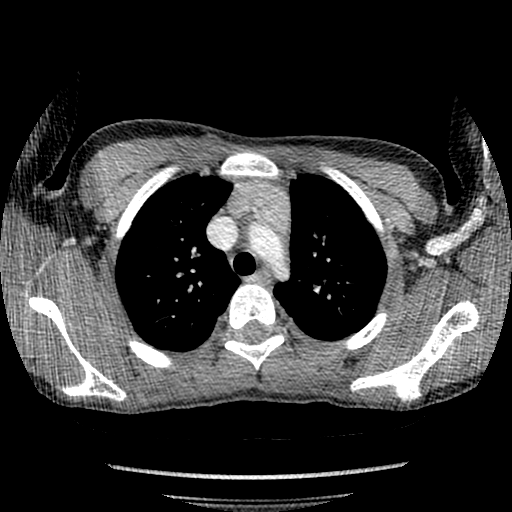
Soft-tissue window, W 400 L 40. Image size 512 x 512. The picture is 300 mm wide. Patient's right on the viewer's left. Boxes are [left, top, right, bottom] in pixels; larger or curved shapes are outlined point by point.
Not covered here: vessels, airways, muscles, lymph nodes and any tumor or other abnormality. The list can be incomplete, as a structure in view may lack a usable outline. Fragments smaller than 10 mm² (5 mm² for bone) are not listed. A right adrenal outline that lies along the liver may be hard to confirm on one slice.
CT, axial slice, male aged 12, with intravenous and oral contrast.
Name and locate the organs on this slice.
Right lung at outline 185,176 217,178 230,185 225,200 205,225 205,238 224,254 239,282 225,308 215,318 211,331 198,345 184,350 165,349 150,343 136,330 118,289 116,265 122,243 142,207 160,189 with a hole 193,245 201,256 190,261 189,250; 49.8 cm². Thymus: [227, 179, 289, 234]; 8.5 cm². The spinal canal is at [241, 320, 266, 344]. Esophagus at [256, 270, 271, 285]. The left lung is at outline 304,174 325,178 348,195 372,228 385,258 385,279 372,315 362,327 337,339 320,339 305,332 274,294 275,287 287,282 292,274 290,186 with a hole 313,283 322,286 318,295 311,290; 43.1 cm². Bones: outline 31,297 46,298 55,304 62,316 66,333 72,345 92,367 124,392 125,396 122,399 114,399 107,395 96,395 93,393 90,395 70,395 64,391 63,388 82,384 86,378 85,370 76,355 70,349 54,321 30,306 29,299; outline 168,168 172,168 173,171 171,171 169,173 169,176 144,200 133,216 127,229 121,236 118,237 116,234 120,219 129,203 137,193 137,191 154,176; outline 131,341 136,341 160,352 169,360 169,364 165,367 156,367 144,361 138,357 133,351 129,344; [222, 153, 278, 178]; outline 277,335 281,335 284,340 265,357 257,368 247,358 227,349 225,346 226,342 230,340 247,345 258,345; [230, 284, 275, 329]; outline 329,169 336,170 344,175 364,193 379,217 382,227 381,229 375,226 368,218 361,206 352,195 328,173 327,170; outline 379,314 385,314 385,321 381,329 367,343 360,347 350,349 347,346 347,342; outline 466,301 473,304 477,311 476,324 472,329 463,331 456,336 441,357 423,373 417,386 420,394 418,396 411,398 408,396 404,399 398,395 396,387 389,383 352,389 352,384 359,378 374,376 409,362 421,351 433,329 444,315 455,305. The skin surface is at outline 68,86 74,86 78,95 75,126 78,139 114,122 140,118 196,122 247,136 318,134 374,138 399,144 424,157 444,174 452,191 456,184 449,165 449,127 456,110 465,112 481,135 495,166 510,212 511,229 510,300 491,355 476,383 457,397 412,411 355,409 321,402 235,401 206,407 124,414 65,407 50,400 37,387 25,366 1,299 1,212 28,139 49,105.